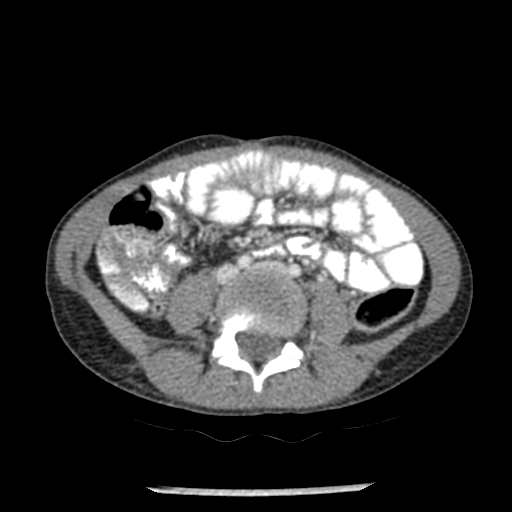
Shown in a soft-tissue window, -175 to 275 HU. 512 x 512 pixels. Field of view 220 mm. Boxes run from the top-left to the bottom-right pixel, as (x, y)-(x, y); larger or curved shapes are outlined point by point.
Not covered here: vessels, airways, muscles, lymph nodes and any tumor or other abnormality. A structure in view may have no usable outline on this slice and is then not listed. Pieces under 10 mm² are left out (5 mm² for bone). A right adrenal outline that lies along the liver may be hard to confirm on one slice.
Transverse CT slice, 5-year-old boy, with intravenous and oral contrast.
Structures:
Large bowel: outline (146, 181) (153, 191) (152, 205) (167, 219) (171, 232) (165, 241) (143, 255) (127, 259) (130, 278) (151, 303) (145, 311) (133, 312) (120, 303) (103, 280) (98, 269) (96, 245) (105, 225) (103, 216) (110, 205) (125, 191); (353, 286)-(416, 331)
Small bowel: outline (249, 148) (337, 168) (372, 182) (401, 214) (419, 246) (422, 255) (419, 282) (393, 282) (372, 292) (354, 289) (340, 282) (307, 255) (297, 252) (265, 258) (252, 255) (257, 248) (299, 235) (342, 250) (357, 249) (349, 239) (333, 231) (311, 225) (273, 228) (231, 226) (187, 213) (174, 205) (178, 219) (174, 242) (191, 254) (195, 262) (177, 279) (160, 318) (154, 318) (151, 314) (153, 299) (134, 281) (130, 269) (131, 260) (145, 258) (173, 235) (171, 221) (155, 205) (152, 180) (234, 156)
Bone: outline (242, 312) (252, 314) (254, 316) (253, 323) (245, 329) (237, 331) (234, 339) (237, 344) (239, 357) (250, 365) (256, 375) (262, 372) (264, 366) (270, 360) (276, 358) (281, 353) (288, 342) (293, 343) (302, 353) (298, 366) (266, 376) (259, 391) (254, 389) (252, 376) (248, 372) (223, 365) (218, 362) (219, 358) (214, 357) (212, 354) (214, 343) (222, 334) (223, 322) (235, 313) (240, 314)
Body surface (skin): outline (202, 135) (247, 138) (292, 135) (320, 140) (364, 160) (427, 200) (457, 234) (471, 269) (471, 304) (465, 324) (452, 345) (430, 365) (375, 397) (338, 409) (303, 414) (217, 416) (185, 411) (124, 391) (82, 364) (61, 338) (46, 292) (46, 258) (56, 226) (74, 204) (110, 178) (174, 143)